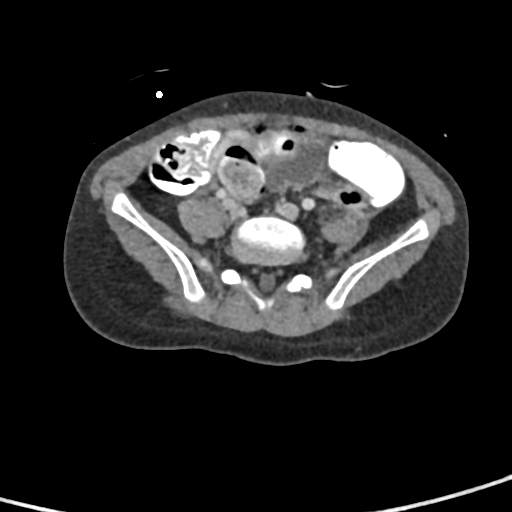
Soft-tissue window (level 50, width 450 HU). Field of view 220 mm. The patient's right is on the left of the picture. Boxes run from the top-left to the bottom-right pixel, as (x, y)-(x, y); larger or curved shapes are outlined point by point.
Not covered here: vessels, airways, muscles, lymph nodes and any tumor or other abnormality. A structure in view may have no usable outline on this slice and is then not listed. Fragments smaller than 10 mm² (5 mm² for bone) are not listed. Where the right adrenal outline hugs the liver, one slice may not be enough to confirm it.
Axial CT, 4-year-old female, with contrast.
On this slice:
Small intestine: outline (264, 123) (300, 124) (330, 136) (326, 163) (332, 171) (332, 181) (298, 183) (279, 192) (268, 191) (268, 179) (261, 163) (270, 157) (295, 159) (298, 154) (297, 134) (284, 129) (264, 132) (254, 150) (239, 143) (227, 145) (216, 167) (220, 187) (207, 196) (177, 196) (161, 190) (150, 180) (148, 163) (161, 144) (197, 131)
Large intestine: outline (271, 131) (293, 133) (298, 141) (296, 155) (294, 157) (271, 155) (264, 158) (259, 166) (265, 176) (267, 188) (265, 195) (252, 204) (240, 203) (227, 193) (220, 182) (218, 177) (220, 160) (226, 149) (232, 145) (239, 145) (255, 151) (260, 139); outline (336, 140) (371, 142) (393, 157) (400, 164) (405, 177) (401, 194) (383, 207) (366, 207) (358, 210) (312, 195) (310, 192) (318, 185) (347, 187) (350, 184) (328, 164) (330, 146)
Bones: outline (119, 193) (122, 193) (127, 198) (135, 210) (152, 229) (180, 250) (187, 258) (203, 291) (203, 296) (199, 300) (192, 301) (184, 295) (184, 288) (180, 274) (164, 248) (146, 231) (112, 210) (114, 198); (221, 270)-(240, 284); (238, 217)-(302, 250); (287, 274)-(311, 291); outline (419, 220) (423, 220) (427, 227) (428, 235) (425, 238) (408, 243) (377, 260) (354, 283) (346, 294) (340, 307) (332, 309) (326, 303) (328, 296) (343, 274) (351, 266) (391, 245)
Skin surface: outline (242, 90) (311, 94) (350, 106) (412, 140) (451, 175) (467, 209) (469, 259) (457, 308) (436, 333) (403, 349) (369, 359) (266, 365) (196, 349) (128, 347) (99, 335) (80, 316) (66, 285) (62, 250) (74, 195) (88, 165) (121, 138) (179, 108) (218, 94)